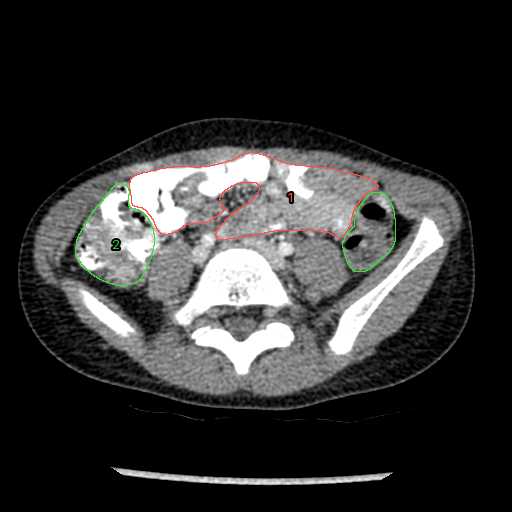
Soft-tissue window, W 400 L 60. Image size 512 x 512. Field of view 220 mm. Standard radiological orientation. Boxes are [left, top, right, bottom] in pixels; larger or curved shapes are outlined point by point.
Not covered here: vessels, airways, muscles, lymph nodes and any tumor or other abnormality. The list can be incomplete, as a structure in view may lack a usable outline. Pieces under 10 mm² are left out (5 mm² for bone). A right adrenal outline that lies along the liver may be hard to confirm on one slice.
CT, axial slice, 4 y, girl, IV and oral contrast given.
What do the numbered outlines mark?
1: small intestine
2: large intestine
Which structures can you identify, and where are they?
Small intestine at outline 248,152 290,164 357,174 373,180 378,186 361,198 342,237 306,229 217,239 215,233 219,226 257,193 259,186 255,182 241,182 226,189 219,198 225,209 211,220 186,224 168,234 160,233 147,212 131,203 129,182 136,174 165,167 208,166; 26.1 cm². Large intestine at outline 116,183 128,187 129,206 147,216 154,233 153,250 143,275 138,281 127,285 115,285 97,278 75,256 78,234 92,211; outline 372,192 384,193 393,207 395,241 390,251 372,267 365,271 353,271 346,261 342,242 347,232 354,225 354,217 359,205; 15.9 cm². Bones at outline 83,291 88,292 109,310 117,314 133,330 128,331 125,335 123,335 117,333 100,320 87,307 84,301 84,295 82,293; outline 230,248 251,249 262,255 269,262 271,271 281,284 288,301 277,305 215,304 195,314 187,324 179,323 175,315 194,294 210,260 221,251; outline 274,322 288,326 293,334 293,339 289,345 270,347 262,350 251,361 248,371 244,374 239,374 235,370 234,364 220,349 213,346 200,345 191,336 198,328 207,327 210,330 221,329 226,331 236,341 243,342 257,331 265,330 269,323; outline 424,218 430,219 434,223 443,241 442,244 416,264 386,294 357,333 351,348 345,353 336,353 329,342 335,335 344,312 376,287 397,267 410,249. The skin surface is at outline 214,117 281,120 324,128 429,169 455,187 465,203 471,223 474,292 460,335 440,359 418,375 390,387 302,409 266,411 193,406 104,383 73,370 44,347 26,319 18,289 20,247 35,211 59,186 90,166 167,128.